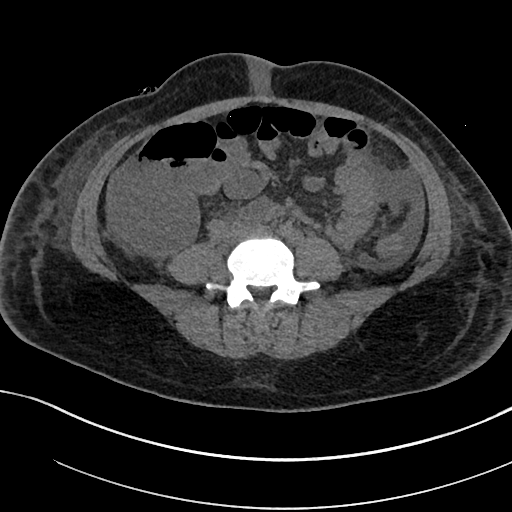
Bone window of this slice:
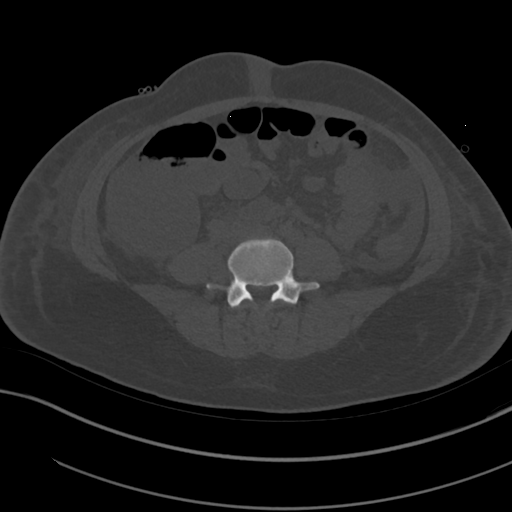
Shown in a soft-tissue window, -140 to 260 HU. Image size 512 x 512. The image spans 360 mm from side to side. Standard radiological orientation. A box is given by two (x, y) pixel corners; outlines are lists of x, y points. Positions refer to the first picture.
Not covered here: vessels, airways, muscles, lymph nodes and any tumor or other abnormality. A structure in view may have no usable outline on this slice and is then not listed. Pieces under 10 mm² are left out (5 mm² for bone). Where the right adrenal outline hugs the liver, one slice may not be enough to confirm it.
CT, axial slice, female, 15 years old.
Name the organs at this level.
Large bowel and small bowel.
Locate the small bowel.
Outline (250, 105) (282, 105) (313, 114) (344, 117) (368, 128) (370, 136) (361, 162) (374, 176) (379, 203) (371, 226) (352, 249) (341, 250) (325, 235) (290, 213) (268, 223) (243, 219) (238, 215) (239, 209) (253, 200) (229, 199) (221, 188) (213, 196) (197, 196) (194, 176) (217, 147) (216, 122) (222, 120) (229, 110) with a hole (280, 133) (305, 139) (308, 142) (307, 153) (312, 158) (334, 153) (339, 144) (343, 144) (347, 162) (333, 170) (333, 191) (341, 201) (340, 214) (333, 222) (318, 224) (292, 198) (287, 197) (282, 206) (259, 194) (268, 184) (271, 171) (264, 162) (252, 158) (246, 138) (253, 136) (262, 154) (272, 160) (283, 142); (302, 175)-(326, 192); area 68.9 cm².
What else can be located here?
- Large bowel: outline (195, 120) (212, 125) (217, 136) (214, 149) (195, 170) (192, 179) (192, 189) (200, 209) (197, 237) (187, 247) (168, 257) (135, 255) (123, 248) (108, 230) (108, 181) (154, 131); (376, 233)-(403, 260); area 55.9 cm²
- Bone: outline (268, 238) (280, 241) (290, 251) (293, 256) (291, 271) (297, 282) (316, 282) (319, 286) (302, 290) (293, 304) (280, 299) (270, 301) (271, 295) (278, 287) (275, 284) (249, 283) (245, 287) (252, 299) (244, 299) (234, 307) (228, 303) (226, 289) (206, 286) (217, 284) (228, 287) (234, 278) (228, 267) (228, 258) (235, 248) (247, 240)
- Body surface (skin): outline (222, 52) (249, 54) (285, 65) (323, 60) (370, 74) (418, 108) (465, 157) (511, 226) (511, 331) (484, 363) (446, 385) (427, 391) (333, 409) (267, 413) (181, 403) (121, 385) (23, 341) (1, 320) (1, 227) (18, 191) (36, 165) (69, 132) (103, 108) (131, 96) (149, 94) (161, 88) (183, 66)